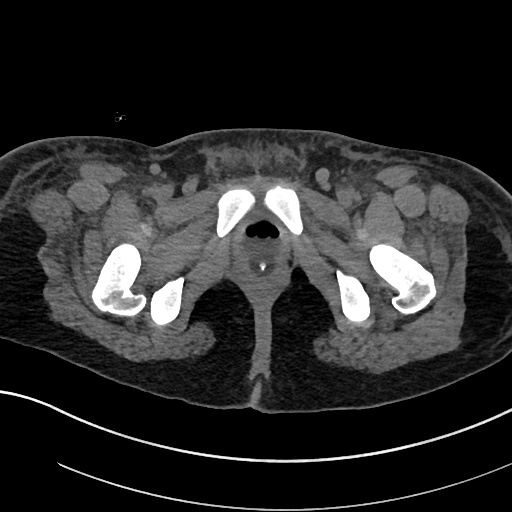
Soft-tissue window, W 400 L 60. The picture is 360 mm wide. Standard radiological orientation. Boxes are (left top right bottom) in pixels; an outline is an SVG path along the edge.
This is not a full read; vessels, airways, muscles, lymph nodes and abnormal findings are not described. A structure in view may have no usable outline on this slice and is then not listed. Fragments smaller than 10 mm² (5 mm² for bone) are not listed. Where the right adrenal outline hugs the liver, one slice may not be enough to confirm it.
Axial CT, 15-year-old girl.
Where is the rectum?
At (253 300 270 313).
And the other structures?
- Urinary bladder: outline M257 210L267 212L280 221L289 244V254L285 266L277 275L266 279H256L243 274L237 268L233 258V241L236 229L246 217Z
- Uterus and cervix: (248 280 275 299)
- Right proximal femur: outline M124 242L136 246L141 254V266L130 290L133 294H143L146 303L135 316H120L102 312L96 307L91 296L100 270L108 255L116 246Z
- Left proximal femur: outline M378 243L393 246L419 262L433 275L436 294L428 305L412 314L401 313L392 306L391 298L398 291L376 273L369 260L370 248Z
- Other bones: (150 278 183 324); (217 189 254 236); outline M277 186L286 189H291L297 197L299 205V216L302 224V230L299 234H295L291 231L284 222L269 208L265 202L267 192Z; (336 271 369 322)
- Outer skin contour: outline M225 128L323 130L384 146L431 152L470 164L509 190L510 355L436 391L378 407L267 413L257 409H215L160 397L107 379L41 349L0 338L1 154L35 140L57 136H110L160 145L190 134Z